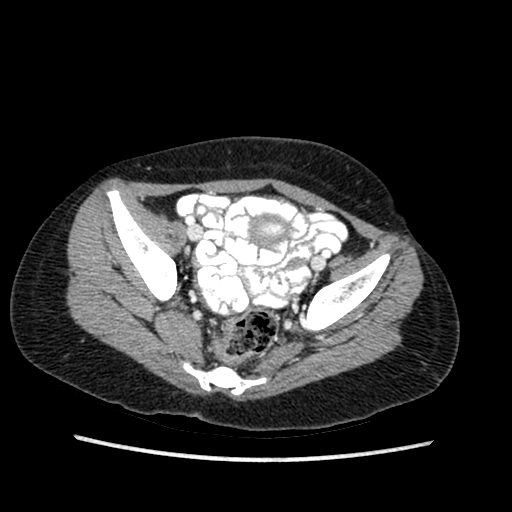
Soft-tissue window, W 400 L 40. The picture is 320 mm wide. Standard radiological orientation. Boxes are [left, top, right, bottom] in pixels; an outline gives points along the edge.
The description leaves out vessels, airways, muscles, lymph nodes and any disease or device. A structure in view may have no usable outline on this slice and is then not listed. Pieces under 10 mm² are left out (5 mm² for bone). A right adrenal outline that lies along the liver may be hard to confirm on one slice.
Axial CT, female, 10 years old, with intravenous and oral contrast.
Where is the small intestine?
Outline 193,193 227,196 233,202 243,196 282,198 301,212 333,215 345,225 347,237 338,252 325,247 309,259 310,280 285,306 274,308 250,304 234,315 217,313 201,301 196,289 194,250 206,228 192,214 183,217 176,210 178,200.
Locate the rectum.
Outline 252,308 267,310 274,314 278,320 278,331 271,347 234,366 220,363 216,359 212,348 213,334 224,321 240,316.
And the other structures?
Urinary bladder: outline 265,214 279,216 287,223 287,233 281,239 274,242 262,242 255,239 252,236 250,232 251,223 257,217
Bones: outline 114,190 118,192 120,199 140,229 175,264 176,289 166,300 157,298 150,291 122,245 107,194; outline 185,363 189,364 193,369 205,373 211,372 216,368 223,366 232,370 242,380 258,380 260,378 266,379 263,383 247,387 239,394 232,393 232,390 235,388 234,387 220,387 212,382 208,384 210,388 207,390 200,385 198,379 195,376 184,369 183,365; outline 384,254 389,255 385,269 373,289 354,308 319,330 305,327 309,322 310,306 322,288 359,271
Skin surface: outline 232,136 287,137 326,144 358,160 383,183 418,242 445,274 457,307 459,340 455,359 445,378 432,392 343,425 317,430 255,433 226,429 188,417 134,413 47,375 23,355 10,322 12,285 30,240 51,212 83,182 110,164 184,144